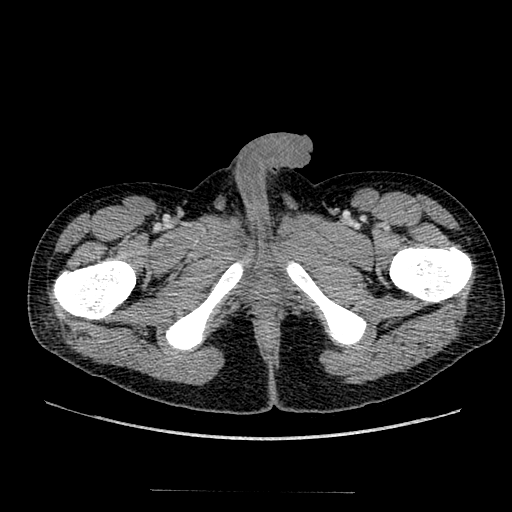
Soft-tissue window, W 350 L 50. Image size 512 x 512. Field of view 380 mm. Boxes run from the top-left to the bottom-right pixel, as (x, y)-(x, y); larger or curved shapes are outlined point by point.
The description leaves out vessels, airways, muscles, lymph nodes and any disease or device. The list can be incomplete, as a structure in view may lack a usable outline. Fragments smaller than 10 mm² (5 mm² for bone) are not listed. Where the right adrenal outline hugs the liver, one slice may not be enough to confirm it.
Transverse CT slice, 15 y, male, with intravenous and oral contrast.
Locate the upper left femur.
Outline (447, 247) (463, 251) (471, 263) (467, 281) (456, 294) (445, 299) (424, 299) (402, 289) (390, 277) (389, 268) (397, 252) (407, 248).
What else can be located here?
Upper right femur: outline (116, 260) (124, 261) (131, 267) (135, 275) (135, 284) (126, 298) (114, 309) (102, 317) (91, 319) (75, 315) (63, 307) (54, 292) (56, 281) (62, 273)
Remaining bones: outline (235, 263) (241, 266) (242, 271) (240, 278) (212, 308) (206, 320) (200, 342) (189, 349) (174, 347) (166, 337) (167, 330) (178, 320) (199, 307) (207, 299) (224, 273); outline (291, 263) (298, 264) (328, 299) (360, 317) (365, 322) (366, 325) (363, 333) (357, 341) (345, 344) (331, 335) (328, 323) (319, 306) (290, 277) (287, 268)
Body surface (skin): outline (279, 132) (299, 134) (309, 140) (311, 154) (303, 172) (315, 182) (352, 172) (400, 172) (428, 180) (458, 200) (481, 227) (499, 270) (506, 306) (494, 337) (420, 387) (385, 403) (347, 413) (272, 410) (247, 417) (193, 411) (146, 399) (81, 371) (41, 345) (28, 316) (30, 265) (41, 237) (64, 208) (92, 190) (115, 184) (152, 182) (178, 188) (193, 187) (229, 164) (252, 140)